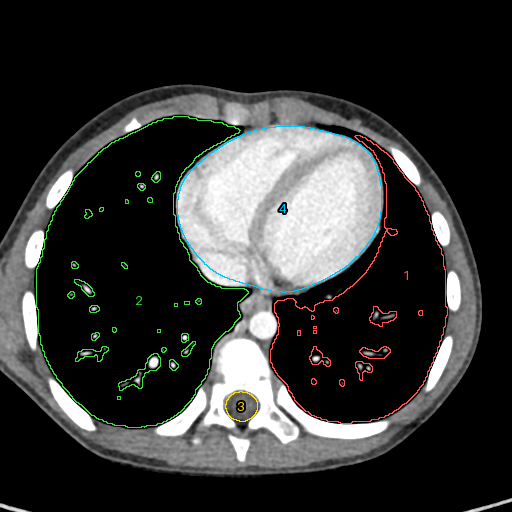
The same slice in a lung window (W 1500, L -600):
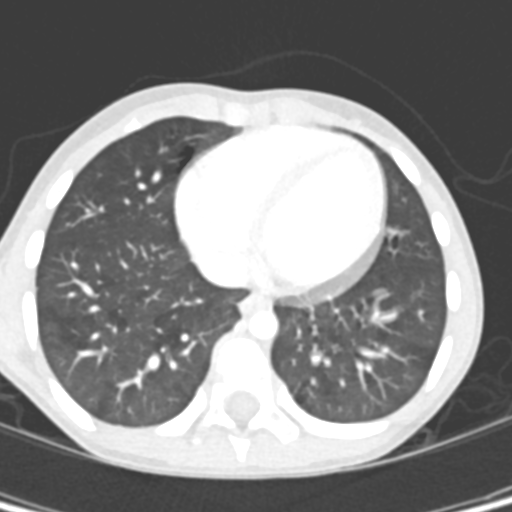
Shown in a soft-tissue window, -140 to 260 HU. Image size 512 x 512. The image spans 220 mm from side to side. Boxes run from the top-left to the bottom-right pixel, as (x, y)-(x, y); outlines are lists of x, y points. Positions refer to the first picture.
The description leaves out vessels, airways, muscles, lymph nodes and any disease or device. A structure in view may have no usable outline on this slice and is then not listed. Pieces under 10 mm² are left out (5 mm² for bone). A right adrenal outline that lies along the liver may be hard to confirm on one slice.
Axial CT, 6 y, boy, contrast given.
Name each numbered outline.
1: left lung
2: right lung
3: spinal canal
4: heart
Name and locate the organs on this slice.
- Right lung: outline (173, 116) (222, 122) (240, 130) (204, 151) (184, 170) (173, 194) (173, 213) (179, 238) (200, 274) (216, 286) (244, 288) (248, 293) (237, 303) (240, 317) (214, 343) (207, 374) (180, 412) (156, 425) (114, 425) (91, 415) (76, 402) (56, 378) (44, 356) (38, 333) (36, 268) (52, 215) (74, 177) (111, 142) (152, 122) with a hole (75, 279) (86, 283) (94, 294) (89, 296) with a hole (103, 346) (108, 349) (99, 361) (96, 354) (75, 360) (79, 351) (100, 351) with a hole (154, 353) (160, 358) (160, 365) (144, 373) (142, 386) (139, 388) (131, 384) (120, 390) (118, 384) (144, 369) (147, 359)
- Heart: outline (275, 126) (304, 126) (350, 138) (373, 158) (381, 185) (379, 222) (359, 255) (329, 277) (302, 289) (285, 292) (235, 281) (210, 269) (186, 241) (177, 215) (180, 186) (196, 164) (237, 136)
- Spinal canal: outline (239, 391) (251, 394) (257, 401) (257, 410) (255, 414) (245, 421) (239, 421) (231, 418) (228, 415) (225, 408) (226, 400) (228, 397) (234, 392)
- Esophagus: (241, 294)-(264, 312)
- Left lung: outline (355, 135) (365, 137) (386, 152) (421, 197) (443, 255) (447, 315) (437, 352) (417, 392) (384, 417) (340, 423) (311, 415) (294, 400) (272, 367) (270, 349) (278, 333) (278, 318) (274, 312) (277, 300) (293, 298) (298, 307) (305, 306) (312, 311) (315, 304) (331, 300) (351, 286) (366, 271) (378, 251) (386, 230) (386, 184) (373, 151) with a hole (374, 306) (382, 313) (395, 311) (396, 316) (381, 326) (375, 324) (369, 319) with a hole (314, 346) (330, 361) (328, 366) (322, 360) (317, 364) (311, 362) (309, 357) with a hole (384, 346) (390, 351) (383, 358) (369, 358) (359, 351) (363, 347) (378, 351) with a hole (357, 361) (372, 367) (370, 372) (362, 372) (361, 380) (355, 366)
- Bones: outline (27, 292) (31, 293) (33, 296) (35, 305) (37, 334) (34, 348) (30, 345) (28, 341) (23, 319) (22, 302); (25, 231)-(43, 267); (46, 171)-(71, 207); outline (50, 380) (53, 380) (58, 384) (65, 393) (89, 416) (94, 429) (88, 430) (80, 427) (61, 408) (51, 391) (49, 382); (125, 119)-(140, 131); outline (200, 389) (205, 394) (205, 406) (186, 430) (177, 435) (159, 434) (156, 431) (157, 428) (181, 414) (190, 405); outline (234, 339) (250, 340) (259, 348) (269, 370) (273, 403) (297, 428) (297, 436) (294, 439) (283, 443) (264, 426) (251, 428) (249, 422) (259, 411) (260, 402) (254, 394) (244, 389) (236, 389) (223, 398) (222, 407) (234, 423) (232, 427) (218, 423) (204, 423) (204, 418) (210, 410) (213, 387) (224, 383) (224, 375) (218, 369) (220, 350) (227, 342); (230, 436)-(249, 461); (231, 118)-(238, 123); outline (281, 386) (285, 388) (291, 400) (300, 410) (323, 422) (333, 424) (369, 424) (386, 422) (387, 424) (381, 431) (361, 438) (335, 438) (312, 433) (278, 403) (277, 395); (392, 148)-(420, 184); outline (449, 336) (452, 340) (452, 345) (446, 364) (434, 386) (431, 389) (427, 390) (426, 387) (430, 371) (443, 341); (432, 212)-(449, 245); (447, 272)-(460, 310)
- Skin surface: outline (171, 85) (203, 85) (244, 92) (297, 90) (346, 100) (392, 126) (422, 156) (445, 188) (463, 224) (477, 267) (481, 291) (479, 336) (465, 372) (448, 396) (421, 425) (388, 451) (351, 467) (308, 475) (206, 477) (147, 471) (95, 455) (16, 385) (1, 376) (1, 232) (14, 217) (42, 169) (76, 131) (108, 107) (131, 95)